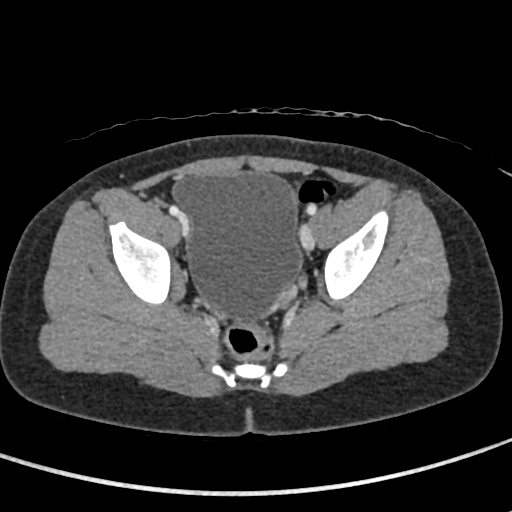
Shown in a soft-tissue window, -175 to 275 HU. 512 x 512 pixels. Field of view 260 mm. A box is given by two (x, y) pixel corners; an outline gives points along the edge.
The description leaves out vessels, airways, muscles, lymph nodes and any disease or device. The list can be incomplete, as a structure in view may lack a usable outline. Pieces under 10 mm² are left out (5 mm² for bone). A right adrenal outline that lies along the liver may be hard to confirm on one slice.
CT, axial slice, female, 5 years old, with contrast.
Anatomy:
The urinary bladder is at outline (231, 171) (278, 175) (289, 183) (297, 203) (296, 235) (302, 254) (301, 272) (284, 286) (272, 312) (253, 321) (219, 315) (198, 294) (188, 265) (189, 223) (172, 196) (172, 188) (181, 177); 39.0 cm². Rectum: (224, 323)-(274, 362); 4.4 cm². The large intestine is at (297, 177)-(338, 204); 2.5 cm². Bones: outline (117, 223) (123, 223) (134, 233) (161, 246) (167, 253) (169, 258) (169, 286) (167, 294) (161, 302) (151, 303) (139, 297) (120, 272) (114, 257) (110, 232) (111, 227); (214, 367)-(233, 384); outline (244, 364) (252, 364) (261, 367) (268, 378) (268, 382) (264, 384) (258, 377) (244, 377) (239, 375) (236, 372) (237, 368); (275, 365)-(285, 375); outline (381, 212) (387, 217) (387, 227) (381, 250) (373, 266) (360, 284) (349, 294) (340, 298) (332, 297) (328, 292) (324, 273) (329, 254) (335, 247). The skin surface is at outline (232, 133) (280, 134) (371, 150) (412, 167) (455, 199) (473, 219) (482, 236) (501, 295) (501, 340) (495, 361) (486, 376) (466, 393) (413, 413) (354, 427) (283, 436) (195, 438) (139, 431) (59, 413) (20, 395) (1, 375) (1, 281) (32, 218) (71, 184) (108, 162) (179, 140).